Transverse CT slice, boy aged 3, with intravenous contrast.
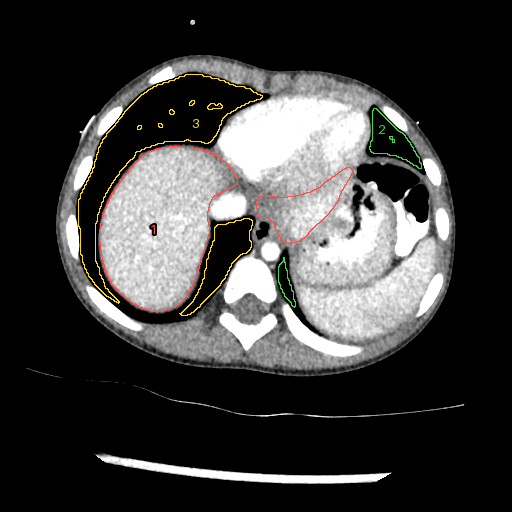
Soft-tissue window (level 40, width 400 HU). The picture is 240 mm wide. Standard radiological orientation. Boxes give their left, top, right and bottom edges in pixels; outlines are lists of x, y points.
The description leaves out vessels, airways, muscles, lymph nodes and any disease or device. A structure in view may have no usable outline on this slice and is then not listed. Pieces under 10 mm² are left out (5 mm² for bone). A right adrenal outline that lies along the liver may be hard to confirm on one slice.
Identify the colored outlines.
1: liver
2: left lung
3: right lung
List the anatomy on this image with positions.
Vertebral canal at left=233, top=293, right=265, bottom=325. Right lung: outline (185, 74) (218, 78) (250, 88) (262, 97) (228, 113) (210, 142) (187, 139) (158, 143) (137, 151) (119, 172) (103, 198) (95, 224) (95, 260) (105, 287) (118, 303) (94, 284) (84, 268) (80, 254) (78, 199) (92, 171) (102, 139) (124, 111) (148, 89); outline (243, 218) (252, 220) (249, 231) (250, 249) (246, 253) (241, 254) (231, 264) (220, 285) (199, 307) (190, 314) (181, 315) (179, 313) (193, 300) (204, 277) (206, 259) (214, 239) (214, 227) (217, 224) (225, 224); area 28.2 cm². The left lung is at left=278, top=257, right=295, bottom=307; outline (373, 108) (376, 108) (399, 131) (405, 135) (419, 157) (421, 168) (418, 168) (405, 159) (395, 155) (389, 155) (386, 153) (373, 153) (370, 151) (369, 146) (372, 139); area 4.2 cm². Heart: outline (286, 94) (325, 96) (358, 108) (367, 118) (367, 139) (353, 163) (340, 168) (311, 189) (288, 195) (253, 191) (220, 153) (218, 137) (233, 115) (263, 100); area 25.3 cm². The esophagus is at left=252, top=220, right=273, bottom=243. The liver is at outline (168, 146) (199, 148) (215, 154) (228, 164) (237, 183) (215, 195) (209, 204) (209, 234) (196, 277) (186, 297) (175, 307) (156, 312) (132, 303) (111, 284) (102, 260) (99, 229) (112, 192) (131, 166) (145, 153); outline (346, 167) (350, 167) (352, 173) (337, 202) (329, 213) (301, 240) (292, 243) (283, 241) (274, 224) (268, 218) (257, 215) (256, 201) (260, 196) (286, 197) (309, 192); area 41.0 cm². Spleen at outline (428, 236) (433, 236) (437, 245) (435, 271) (419, 305) (399, 327) (375, 339) (353, 341) (322, 331) (307, 318) (296, 294) (297, 283) (332, 290) (367, 286) (389, 275); area 15.6 cm². Stomach: outline (355, 182) (375, 190) (394, 210) (393, 254) (387, 271) (374, 281) (350, 288) (319, 287) (299, 281) (294, 272) (296, 245) (333, 211) (345, 188); area 16.9 cm². Large bowel: outline (361, 154) (401, 161) (419, 172) (429, 182) (431, 193) (429, 232) (403, 258) (395, 256) (397, 216) (393, 204) (375, 188) (353, 178) (354, 165); area 9.2 cm². Bone at left=65, top=215, right=78, bottom=257; left=73, top=156, right=92, bottom=189; outline (88, 286) (95, 289) (128, 318) (139, 324) (141, 328) (138, 330) (130, 329) (104, 313) (92, 301) (86, 288); left=97, top=107, right=121, bottom=134; left=150, top=67, right=174, bottom=83; outline (225, 312) (230, 313) (240, 323) (246, 325) (256, 325) (268, 314) (272, 314) (275, 317) (276, 323) (269, 331) (258, 338) (247, 349) (245, 349) (239, 339) (220, 322) (220, 317); left=224, top=256, right=276, bottom=303; outline (285, 305) (287, 305) (296, 317) (310, 331) (316, 335) (339, 344) (354, 346) (359, 348) (360, 351) (348, 356) (334, 356) (326, 354) (301, 342) (294, 336) (288, 327) (283, 312) (283, 307); left=383, top=106, right=407, bottom=130; outline (438, 273) (441, 274) (443, 279) (442, 286) (432, 304) (423, 313) (417, 315) (420, 308) (420, 303) (422, 301) (428, 285) (432, 278); left=423, top=158, right=441, bottom=185; left=435, top=208, right=449, bottom=239. Body surface (skin) at outline (195, 56) (228, 58) (272, 70) (329, 72) (355, 79) (394, 104) (423, 135) (441, 164) (449, 186) (455, 225) (454, 254) (449, 283) (441, 303) (423, 329) (404, 346) (364, 367) (326, 375) (292, 376) (200, 367) (163, 359) (136, 347) (102, 324) (81, 301) (62, 260) (57, 237) (57, 213) (64, 181) (82, 134) (94, 116) (132, 82) (167, 62).